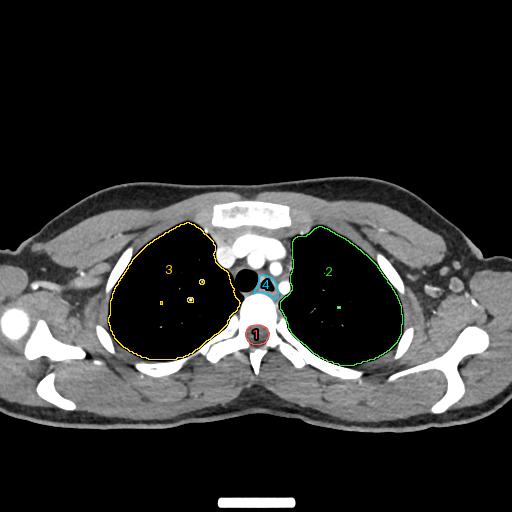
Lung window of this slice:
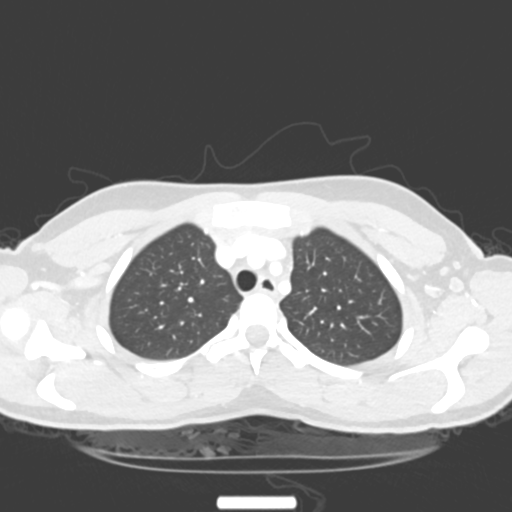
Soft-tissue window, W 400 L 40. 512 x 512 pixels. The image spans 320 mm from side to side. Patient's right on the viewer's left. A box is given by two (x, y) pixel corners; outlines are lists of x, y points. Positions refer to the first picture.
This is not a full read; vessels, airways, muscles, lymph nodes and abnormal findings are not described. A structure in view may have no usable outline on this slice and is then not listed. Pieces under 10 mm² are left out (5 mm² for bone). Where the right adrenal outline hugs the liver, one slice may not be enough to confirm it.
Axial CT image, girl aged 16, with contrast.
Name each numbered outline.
1: spinal canal
2: left lung
3: right lung
4: esophagus
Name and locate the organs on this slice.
Right lung: outline (186, 222) (200, 228) (213, 241) (215, 261) (228, 272) (240, 303) (227, 324) (192, 353) (176, 359) (141, 357) (123, 347) (110, 330) (108, 317) (112, 293) (132, 259) (147, 244); 48.8 cm². The spinal canal is at (245, 325)-(269, 344). The esophagus is at (253, 275)-(278, 299); 1.6 cm². Left lung: outline (318, 226) (345, 238) (366, 254) (397, 295) (402, 314) (401, 334) (389, 350) (374, 359) (354, 365) (327, 361) (313, 353) (288, 328) (280, 301) (292, 289) (292, 241); 47.1 cm². Bones: (1, 309)-(28, 339); outline (39, 320) (43, 320) (45, 322) (54, 339) (64, 344) (79, 347) (85, 355) (82, 358) (72, 358) (68, 360) (53, 360) (46, 355) (41, 355) (34, 359) (28, 359) (24, 352) (26, 344) (36, 328); outline (49, 374) (54, 375) (54, 389) (60, 396) (71, 401) (75, 405) (73, 409) (64, 409) (44, 399) (38, 394) (38, 384); outline (97, 326) (102, 327) (107, 332) (112, 343) (113, 352) (108, 351) (102, 345) (97, 335); outline (128, 249) (131, 249) (131, 256) (129, 261) (113, 285) (109, 290) (107, 290) (107, 283) (112, 270) (122, 255); outline (182, 359) (186, 359) (176, 371) (163, 376) (148, 375) (140, 371) (136, 366) (140, 363) (168, 363); outline (254, 294) (263, 294) (273, 302) (276, 312) (275, 322) (277, 324) (282, 318) (290, 334) (313, 355) (330, 364) (359, 372) (360, 375) (357, 378) (341, 378) (310, 363) (296, 367) (282, 353) (279, 344) (266, 345) (269, 331) (260, 323) (251, 324) (246, 328) (244, 334) (248, 343) (247, 347) (227, 353) (215, 362) (210, 361) (199, 350) (222, 332) (233, 316) (240, 319) (243, 302) (248, 296); (212, 201)-(291, 227); (250, 349)-(265, 373); outline (379, 255) (389, 262) (399, 276) (403, 284) (402, 292) (389, 280) (380, 267) (377, 260) (377, 257); outline (468, 327) (476, 327) (484, 331) (488, 336) (488, 344) (483, 351) (465, 355) (458, 362) (456, 369) (464, 385) (464, 392) (457, 401) (443, 411) (432, 411) (432, 407) (447, 392) (447, 378) (441, 370) (430, 368) (401, 375) (393, 380) (390, 379) (390, 377) (396, 373) (441, 357); outline (409, 328) (413, 329) (413, 335) (410, 344) (408, 348) (397, 358) (395, 356) (398, 345) (404, 332). Skin surface: outline (333, 176) (376, 178) (398, 185) (423, 200) (485, 254) (510, 257) (509, 403) (468, 423) (394, 433) (334, 429) (265, 413) (161, 429) (57, 427) (1, 413) (1, 249) (17, 246) (75, 203) (118, 184) (265, 184).